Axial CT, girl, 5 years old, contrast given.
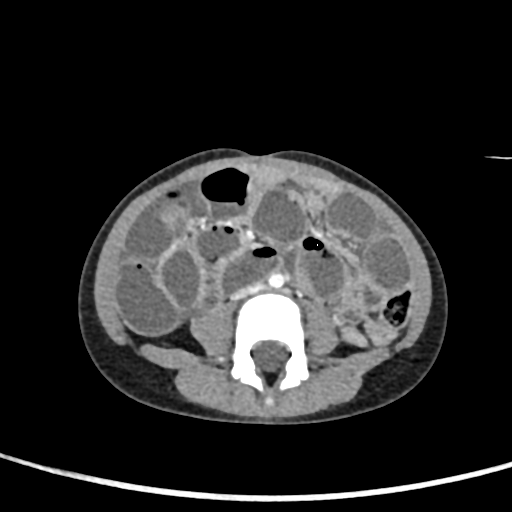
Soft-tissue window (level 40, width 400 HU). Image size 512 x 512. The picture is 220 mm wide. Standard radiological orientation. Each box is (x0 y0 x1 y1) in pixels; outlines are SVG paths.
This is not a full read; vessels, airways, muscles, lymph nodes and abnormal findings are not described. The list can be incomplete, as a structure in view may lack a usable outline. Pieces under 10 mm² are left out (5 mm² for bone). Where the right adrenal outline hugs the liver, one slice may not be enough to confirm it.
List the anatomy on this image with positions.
Small intestine: outline M239 162H255L288 172L327 178L360 195L380 213L404 244L413 267L411 281L386 295L377 311L355 323L338 325L326 303L305 295L285 272L275 271L217 306L191 317L170 333L149 337L131 329L121 318L113 295L116 267L131 222L166 188Z; about 64.5 cm² on this slice
Large intestine: outline M406 286H411L414 290L413 307L407 324L392 342L376 348H359L347 343L339 336L338 332L344 326L354 327L364 335L366 333L364 328L365 319L370 317L376 320L385 298Z; about 4.3 cm² on this slice
Skeleton: outline M261 294L282 295L298 307L308 376L296 386L280 388L292 352L287 344L276 339L258 340L249 350L255 374L261 380L260 390L243 383L231 373L240 310L248 300Z
Outer skin contour: outline M210 150L247 153L302 151L323 156L371 181L413 220L439 262L445 282L447 317L437 356L412 389L386 405L337 422L264 425L199 419L155 409L127 396L105 378L86 348L78 315L80 277L89 249L110 213L133 188L180 159Z